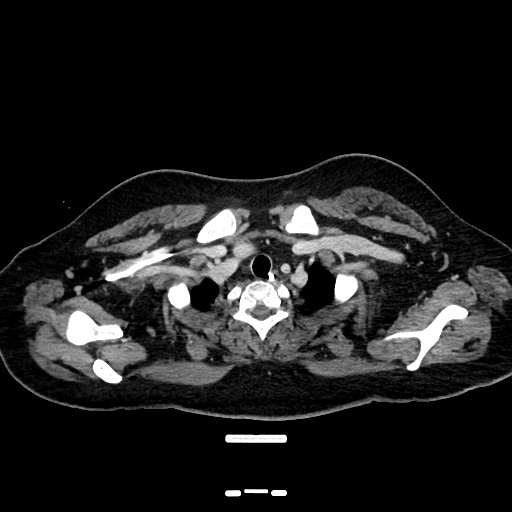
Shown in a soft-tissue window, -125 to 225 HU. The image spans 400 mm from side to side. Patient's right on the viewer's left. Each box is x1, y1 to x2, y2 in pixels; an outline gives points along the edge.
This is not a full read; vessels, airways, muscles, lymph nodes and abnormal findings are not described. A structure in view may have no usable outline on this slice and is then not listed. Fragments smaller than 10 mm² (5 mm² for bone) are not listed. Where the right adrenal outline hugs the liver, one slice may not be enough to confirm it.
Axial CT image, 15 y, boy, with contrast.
Structures:
Spinal canal: x1=252 y1=304 x2=269 y2=320
Right lung: x1=192 y1=281 x2=215 y2=309
Left lung: x1=305 y1=266 x2=333 y2=307
Esophagus: x1=264 y1=269 x2=278 y2=282
Skeleton: outline [76, 311, 83, 312, 98, 326, 118, 326, 122, 332, 122, 335, 120, 337, 111, 339, 96, 339, 83, 344, 73, 343, 68, 339, 66, 332, 68, 329, 70, 317]; outline [97, 359, 105, 362, 121, 377, 121, 379, 117, 382, 108, 382, 97, 375, 93, 370, 93, 363]; x1=168 y1=283 x2=189 y2=308; x1=198 y1=210 x2=235 y2=242; x1=228 y1=287 x2=240 y2=299; outline [256, 281, 269, 283, 276, 293, 282, 285, 287, 289, 288, 292, 286, 297, 278, 296, 280, 300, 278, 307, 268, 306, 261, 299, 257, 298, 252, 307, 246, 308, 244, 310, 248, 315, 257, 320, 265, 320, 274, 315, 278, 310, 287, 312, 288, 314, 284, 318, 277, 321, 266, 332, 262, 339, 252, 325, 245, 321, 236, 319, 233, 316, 240, 308, 240, 298, 246, 287, 248, 284]; x1=286 y1=206 x2=317 y2=234; x1=335 y1=274 x2=357 y2=301; outline [449, 305, 456, 305, 464, 308, 467, 311, 466, 316, 461, 319, 453, 318, 449, 320, 443, 326, 437, 340, 424, 354, 419, 365, 415, 369, 408, 369, 407, 367, 415, 361, 419, 355, 421, 347, 420, 340, 414, 336, 394, 337, 389, 339, 387, 338, 398, 332, 412, 332, 425, 329, 438, 314]
Outer skin contour: outline [343, 154, 369, 154, 400, 165, 424, 182, 466, 222, 511, 247, 510, 377, 443, 399, 375, 401, 312, 417, 267, 421, 171, 408, 96, 411, 71, 407, 28, 390, 1, 363, 1, 268, 24, 248, 71, 222, 118, 184, 138, 174, 163, 169, 185, 170, 218, 178, 271, 178, 291, 174]